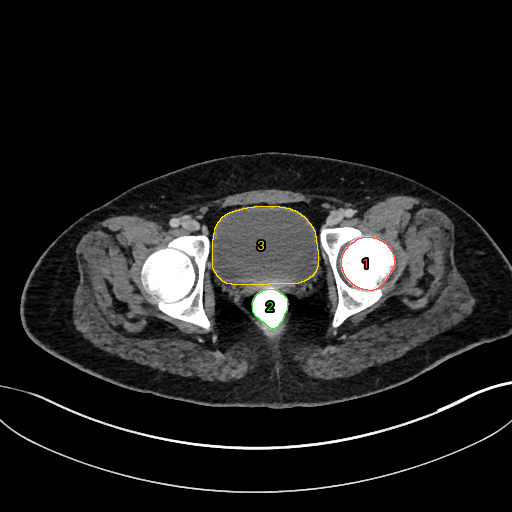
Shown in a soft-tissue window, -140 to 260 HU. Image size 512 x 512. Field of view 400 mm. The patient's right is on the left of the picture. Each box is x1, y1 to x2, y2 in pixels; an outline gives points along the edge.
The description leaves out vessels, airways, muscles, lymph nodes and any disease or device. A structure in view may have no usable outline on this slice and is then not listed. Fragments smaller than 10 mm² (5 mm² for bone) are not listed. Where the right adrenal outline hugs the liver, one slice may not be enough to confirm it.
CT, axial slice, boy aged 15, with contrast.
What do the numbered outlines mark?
1: head of the left femur
2: rectum
3: bladder
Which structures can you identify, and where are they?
- Bladder: outline [254, 206, 290, 208, 307, 219, 315, 231, 318, 250, 318, 266, 312, 276, 298, 283, 231, 284, 216, 275, 212, 268, 212, 239, 217, 222, 229, 212]
- Rectum: x1=252 y1=289 x2=288 y2=329
- Head of the right femur: x1=141 y1=249 x2=194 y2=303
- Head of the left femur: x1=341 y1=237 x2=395 y2=290
- Remaining bones: x1=146 y1=294 x2=156 y2=303; outline [202, 235, 205, 236, 209, 242, 208, 254, 203, 269, 201, 292, 202, 307, 209, 322, 206, 328, 172, 317, 162, 311, 157, 304, 159, 302, 165, 304, 176, 302, 187, 294, 194, 283, 195, 275, 189, 258, 182, 252, 170, 248, 168, 244, 180, 236]; outline [341, 227, 352, 227, 359, 230, 362, 235, 349, 243, 341, 254, 340, 267, 344, 277, 352, 285, 362, 290, 373, 291, 379, 288, 381, 295, 371, 305, 348, 316, 335, 326, 333, 323, 338, 306, 338, 287, 330, 258, 323, 248, 320, 235, 323, 229]
- Body surface (skin): outline [265, 152, 319, 156, 380, 168, 414, 180, 459, 206, 482, 226, 510, 260, 511, 334, 473, 347, 406, 383, 379, 393, 330, 405, 284, 409, 210, 407, 133, 391, 70, 365, 45, 351, 28, 336, 20, 317, 22, 291, 40, 256, 73, 223, 127, 190, 175, 170, 217, 158]